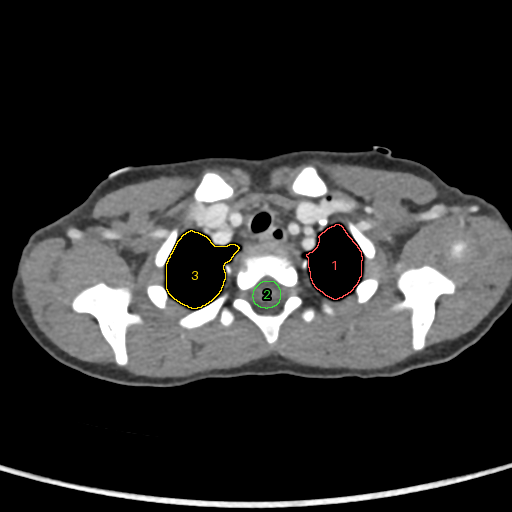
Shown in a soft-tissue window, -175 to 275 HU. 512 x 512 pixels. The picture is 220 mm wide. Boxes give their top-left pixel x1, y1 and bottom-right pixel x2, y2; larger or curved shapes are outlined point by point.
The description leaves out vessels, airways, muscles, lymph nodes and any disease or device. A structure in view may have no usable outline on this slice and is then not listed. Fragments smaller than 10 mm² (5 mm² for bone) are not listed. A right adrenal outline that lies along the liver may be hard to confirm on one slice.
Axial CT image, boy aged 2, contrast given.
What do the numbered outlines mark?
1: left lung
2: vertebral canal
3: right lung
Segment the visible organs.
Vertebral canal: x1=252 y1=281 x2=280 y2=308. The right lung is at outline [190, 230, 206, 236, 215, 246, 235, 244, 239, 247, 223, 266, 225, 279, 219, 293, 211, 301, 197, 308, 180, 303, 166, 289, 168, 258, 177, 241]. Left lung at outline [335, 224, 343, 227, 361, 251, 362, 256, 361, 276, 357, 284, 350, 292, 337, 299, 325, 295, 314, 286, 310, 278, 306, 256, 317, 246, 318, 236]. Esophagus at x1=259 y1=225 x2=287 y2=242. Bone: outline [100, 283, 112, 289, 127, 290, 129, 301, 126, 310, 129, 314, 138, 316, 140, 320, 126, 326, 124, 343, 127, 360, 124, 364, 117, 362, 114, 350, 104, 337, 97, 318, 88, 312, 78, 312, 73, 307, 74, 300, 83, 291]; x1=147 y1=285 x2=166 y2=308; x1=155 y1=231 x2=176 y2=266; outline [222, 297, 224, 299, 217, 313, 212, 319, 201, 325, 191, 328, 185, 327, 180, 323, 180, 321, 189, 314, 208, 306]; x1=195 y1=173 x2=232 y2=202; x1=221 y1=310 x2=232 y2=325; outline [292, 296, 296, 296, 299, 298, 300, 303, 284, 318, 279, 325, 276, 339, 271, 343, 267, 340, 265, 334, 260, 327, 248, 316, 234, 306, 235, 300, 243, 299, 249, 304, 252, 311, 258, 316, 274, 317, 280, 315, 284, 311, 285, 303]; x1=237 y1=256 x2=297 y2=289; x1=292 y1=167 x2=326 y2=196; x1=350 y1=224 x2=374 y2=258; x1=357 y1=279 x2=377 y2=302; outline [424, 266, 434, 269, 450, 280, 454, 285, 454, 290, 452, 293, 442, 293, 435, 299, 434, 317, 425, 334, 424, 344, 419, 349, 415, 349, 413, 346, 412, 327, 413, 310, 410, 307, 397, 306, 406, 298, 398, 282, 403, 273]. The body surface (skin) is at outline [308, 150, 378, 150, 393, 154, 424, 166, 451, 185, 492, 205, 510, 220, 510, 311, 456, 356, 396, 375, 343, 378, 249, 375, 165, 387, 119, 384, 73, 369, 48, 353, 22, 323, 13, 301, 13, 284, 28, 241, 41, 228, 77, 206, 114, 172, 131, 166, 199, 158, 262, 158].